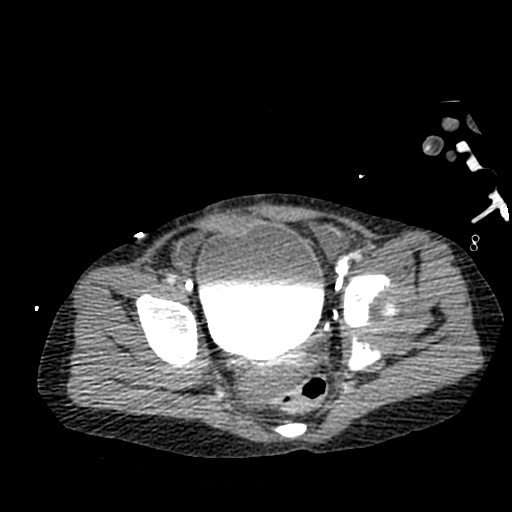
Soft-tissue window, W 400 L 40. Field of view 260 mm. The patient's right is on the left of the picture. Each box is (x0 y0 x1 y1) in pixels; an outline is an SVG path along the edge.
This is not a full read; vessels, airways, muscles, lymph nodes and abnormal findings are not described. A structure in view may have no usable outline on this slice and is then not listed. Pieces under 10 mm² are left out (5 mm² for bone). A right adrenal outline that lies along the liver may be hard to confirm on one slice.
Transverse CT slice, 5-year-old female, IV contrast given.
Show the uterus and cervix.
Outline M303 347L306 348V355L303 360L297 363L277 366L265 364L268 361L277 359L295 349Z; 1.1 cm².
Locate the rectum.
Outline M316 373L325 374L331 384L329 396L324 404L318 409L308 412L292 413L286 410L279 402V398L282 394L297 386L308 376Z; 3.7 cm².
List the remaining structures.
Urinary bladder: outline M255 219L267 220L299 234L313 250L323 280L320 311L311 331L293 347L265 359L236 355L215 343L196 283L198 256L205 242L221 230Z; 36.6 cm²
Bones: outline M145 294L177 302L191 312L196 323L197 334V351L193 359L181 366H175L178 365L176 363L171 364L161 358L149 345L136 305L137 300Z; (276 423 305 437); outline M368 274H382L389 282L385 284L382 289L376 292L367 305L368 309L365 322L369 324L350 326L344 319L343 305L345 289L353 278Z; outline M354 338L358 343H361L363 349L367 346L371 351H376L379 353L377 359L360 369H352L348 361L352 356L351 351L353 348L352 345Z
Skin surface: outline M268 192L321 198L424 228L452 240L467 251L495 295L501 321L483 372L463 404L444 421L368 447L327 453L295 451L235 459L180 455L89 435L69 427L44 398L38 383V368L52 321L82 273L107 252L179 216L227 198Z